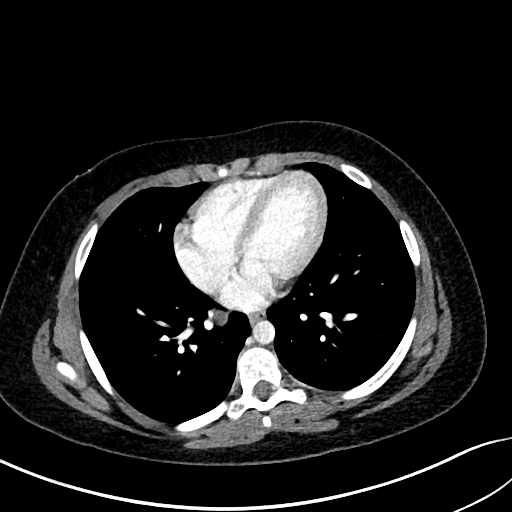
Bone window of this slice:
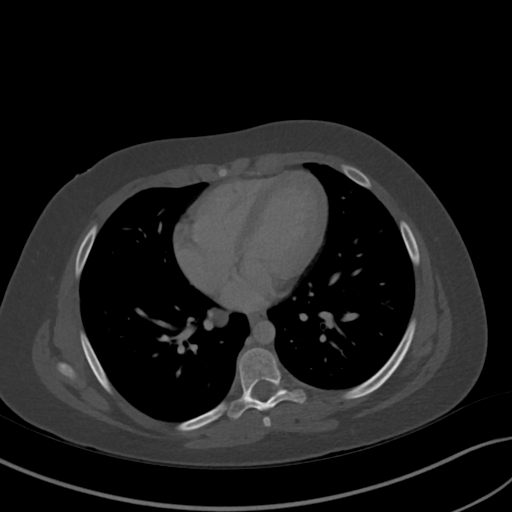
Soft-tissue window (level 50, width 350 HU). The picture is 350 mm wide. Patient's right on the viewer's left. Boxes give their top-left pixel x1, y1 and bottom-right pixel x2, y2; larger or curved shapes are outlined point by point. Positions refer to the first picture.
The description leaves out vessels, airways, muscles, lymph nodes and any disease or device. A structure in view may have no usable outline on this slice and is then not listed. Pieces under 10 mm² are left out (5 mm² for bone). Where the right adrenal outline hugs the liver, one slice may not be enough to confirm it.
CT, axial slice, 10-year-old girl, contrast given.
On this slice:
- Right lung: outline [201, 182, 206, 186, 173, 226, 173, 255, 189, 284, 216, 304, 205, 313, 201, 322, 203, 329, 209, 332, 222, 328, 230, 315, 238, 312, 247, 319, 249, 334, 235, 358, 233, 380, 225, 396, 214, 407, 194, 417, 184, 421, 163, 421, 135, 407, 108, 378, 82, 322, 80, 277, 100, 229, 120, 205, 149, 188, 183, 188] with a hole [135, 307, 176, 329, 168, 330, 142, 318, 135, 313] with a hole [189, 315, 196, 319, 196, 331, 189, 338, 191, 343, 198, 345, 195, 354, 190, 350, 178, 354, 173, 343, 157, 340, 162, 333, 179, 332]
- Heart: outline [291, 170, 314, 177, 325, 196, 325, 224, 315, 252, 294, 278, 256, 309, 246, 311, 220, 304, 181, 268, 174, 248, 178, 222, 208, 189, 220, 182, 269, 177]
- Esophagus: x1=251 y1=312 x2=266 y2=324
- Spinal canal: outline [260, 380, 269, 382, 273, 389, 271, 394, 264, 398, 259, 398, 253, 393, 253, 387]
- Left lung: outline [312, 162, 340, 172, 368, 190, 385, 207, 397, 226, 413, 269, 413, 308, 399, 342, 372, 375, 344, 389, 323, 389, 293, 375, 276, 352, 276, 327, 267, 313, 292, 293, 324, 244, 328, 196, 320, 180, 306, 166] with a hole [359, 267, 362, 270, 353, 276, 351, 273] with a hole [337, 271, 339, 279, 329, 286, 329, 278] with a hole [302, 311, 308, 315, 304, 322, 298, 316] with a hole [319, 311, 330, 311, 344, 335, 322, 324, 317, 315] with a hole [347, 311, 356, 311, 359, 316, 351, 322, 343, 322, 341, 317]
- Bones: x1=58 y1=363 x2=75 y2=378; outline [93, 226, 96, 226, 96, 231, 91, 247, 89, 249, 79, 274, 76, 276, 75, 260, 78, 249, 83, 239]; outline [81, 332, 87, 339, 105, 375, 111, 392, 106, 390, 98, 381, 92, 371, 81, 345]; outline [222, 403, 227, 408, 217, 418, 212, 421, 193, 430, 182, 431, 178, 429, 178, 426, 182, 423, 205, 414]; x1=219 y1=169 x2=226 y2=176; outline [252, 348, 262, 348, 275, 358, 280, 373, 280, 382, 276, 386, 270, 381, 261, 378, 253, 386, 251, 395, 265, 402, 279, 388, 289, 392, 301, 390, 305, 395, 302, 403, 283, 399, 273, 407, 265, 410, 248, 407, 237, 418, 228, 415, 230, 405, 239, 399, 243, 393, 238, 369, 239, 360, 245, 352]; x1=263 y1=416 x2=270 y2=426; outline [342, 165, 350, 166, 361, 172, 369, 180, 370, 186, 367, 187, 362, 185, 349, 177, 342, 169]; outline [413, 320, 415, 321, 415, 329, 409, 347, 402, 360, 390, 376, 379, 387, 368, 394, 357, 398, 345, 398, 344, 395, 347, 392, 371, 378, 389, 360, 398, 347, 410, 323]; outline [402, 221, 408, 225, 415, 238, 419, 252, 419, 262, 417, 264, 412, 260, 406, 247, 404, 238, 402, 236, 400, 228, 400, 223]
- Skin surface: outline [288, 120, 331, 122, 377, 140, 417, 173, 451, 219, 475, 273, 487, 330, 485, 355, 479, 374, 456, 405, 417, 429, 367, 445, 287, 463, 215, 468, 136, 461, 76, 445, 30, 423, 1, 401, 1, 297, 34, 226, 61, 188, 109, 155, 132, 146, 159, 140, 227, 134]